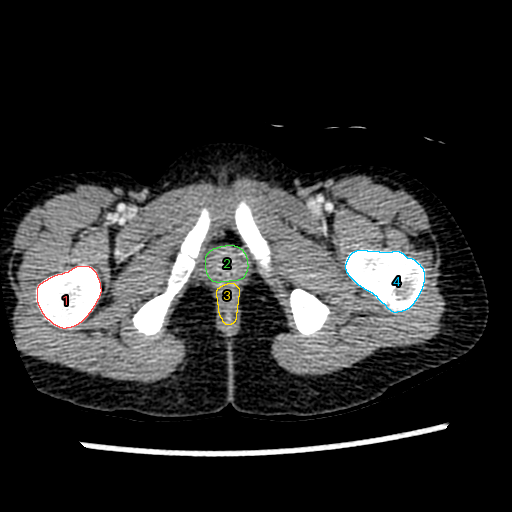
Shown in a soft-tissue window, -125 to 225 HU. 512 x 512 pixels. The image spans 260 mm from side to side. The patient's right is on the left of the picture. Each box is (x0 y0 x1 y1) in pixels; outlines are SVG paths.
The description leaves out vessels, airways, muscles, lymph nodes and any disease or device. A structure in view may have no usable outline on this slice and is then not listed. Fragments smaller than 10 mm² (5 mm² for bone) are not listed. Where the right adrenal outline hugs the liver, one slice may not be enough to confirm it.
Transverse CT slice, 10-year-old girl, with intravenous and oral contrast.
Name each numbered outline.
1: right proximal femur
2: uterus and cervix
3: rectum
4: left proximal femur
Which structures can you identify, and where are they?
- Rectum: outline M227 283H234L239 288L236 319L231 324H225L222 321L218 312L216 297L217 288Z
- Uterus and cervix: outline M225 245H234L243 250L247 258V271L244 277L238 280L220 282L212 281L206 273L205 256L213 248Z
- Right proximal femur: outline M76 266H89L96 272L101 292L95 305L81 322L71 327L62 328L53 324L42 313L37 302V287L48 278L67 272Z
- Left proximal femur: outline M356 250L399 251L420 264L424 271V282L414 303L405 310L393 312L375 295L358 285L345 269L349 255Z
- Other bones: outline M204 211L207 213L209 222L197 256L194 258L193 268L186 281L173 295L159 330L147 335L138 330L134 325L133 318L146 303L167 291L168 281L177 257L181 252L182 244Z; outline M242 204L246 205L249 209V212L259 233L266 242L269 250V260L266 265H263L261 261L250 250L237 227L236 211Z; outline M297 289L303 290L312 295L329 311L321 327L310 334L302 333L297 328L294 321V315L290 304V295L294 290Z
- Skin surface: outline M216 142L256 146L300 170L375 165L404 172L424 184L457 222L483 278L487 320L475 345L462 356L392 388L367 405L315 418L253 416L232 410L187 418L129 412L93 413L46 396L22 359L1 300L2 212L24 189L51 176L114 171L140 180H151L188 150Z